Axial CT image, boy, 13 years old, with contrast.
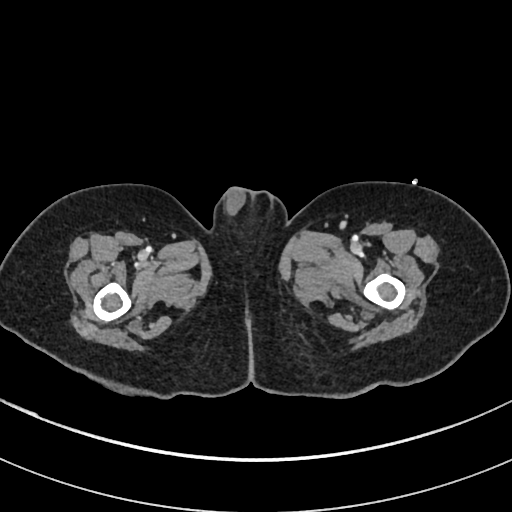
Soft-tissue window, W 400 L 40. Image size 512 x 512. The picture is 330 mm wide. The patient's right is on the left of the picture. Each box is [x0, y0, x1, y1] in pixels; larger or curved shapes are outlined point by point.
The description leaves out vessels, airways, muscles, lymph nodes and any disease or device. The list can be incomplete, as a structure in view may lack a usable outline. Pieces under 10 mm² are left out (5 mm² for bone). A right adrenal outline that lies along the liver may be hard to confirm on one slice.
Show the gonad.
At [226, 187, 244, 214]; area 1.7 cm².
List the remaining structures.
Bone: [93, 283, 131, 321]; [363, 273, 405, 309]
Body surface (skin): outline 365,181 410,182 448,197 483,227 510,269 510,306 499,322 451,365 424,381 401,387 377,387 346,399 281,395 255,387 217,397 184,395 153,399 91,381 1,327 1,258 44,209 67,194 106,184 143,184 168,193 195,218 205,222 220,198 232,188 267,192 295,211 327,190